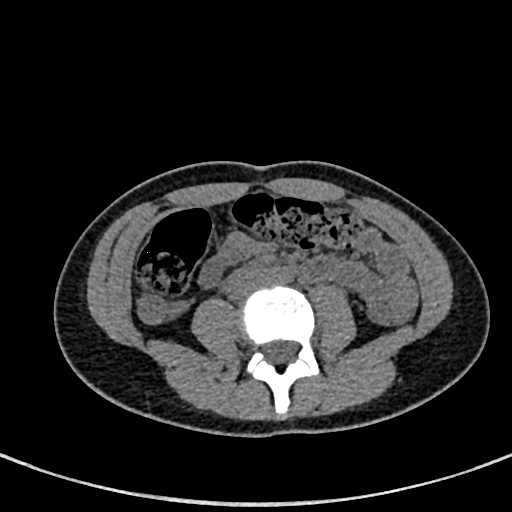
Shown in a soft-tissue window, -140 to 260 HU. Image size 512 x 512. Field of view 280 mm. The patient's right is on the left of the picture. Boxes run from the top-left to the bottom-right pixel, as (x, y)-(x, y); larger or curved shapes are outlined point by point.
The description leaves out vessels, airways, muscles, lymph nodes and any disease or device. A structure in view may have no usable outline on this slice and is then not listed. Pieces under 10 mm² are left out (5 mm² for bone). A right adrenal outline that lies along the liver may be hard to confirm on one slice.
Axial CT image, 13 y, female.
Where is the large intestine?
Outline (189, 207) (207, 208) (214, 223) (211, 245) (195, 266) (184, 294) (185, 297) (195, 298) (195, 301) (186, 313) (172, 321) (162, 325) (146, 324) (136, 312) (136, 299) (142, 293) (134, 272) (136, 256) (159, 219); outline (254, 191) (347, 207) (362, 218) (362, 230) (353, 248) (346, 254) (301, 253) (249, 232) (232, 218) (230, 210) (235, 200); outline (416, 305) (418, 307) (415, 314) (411, 319) (405, 323) (384, 324) (373, 321) (369, 317) (369, 315) (371, 314) (376, 314) (385, 317) (397, 317) (404, 314).
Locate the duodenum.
Outline (268, 255) (271, 256) (270, 260) (265, 267) (255, 275) (225, 291) (218, 291) (219, 283) (227, 275) (254, 258).
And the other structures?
Small intestine: outline (233, 230) (243, 232) (253, 239) (273, 244) (277, 249) (250, 257) (236, 265) (213, 285) (206, 288) (199, 287) (196, 284) (196, 278) (202, 263) (207, 257) (217, 252) (227, 235); outline (368, 226) (380, 230) (398, 246) (406, 257) (417, 284) (416, 301) (398, 314) (371, 310) (349, 287) (335, 282) (308, 279) (292, 266) (304, 258) (356, 258) (358, 241)
Skeleton: outline (276, 286) (295, 290) (309, 304) (313, 314) (313, 329) (308, 341) (318, 369) (316, 374) (298, 377) (290, 384) (287, 391) (289, 403) (283, 413) (276, 411) (274, 392) (269, 384) (255, 378) (248, 370) (248, 364) (256, 353) (260, 353) (261, 359) (281, 375) (299, 358) (303, 346) (298, 341) (281, 338) (256, 343) (249, 336) (244, 321) (244, 308) (248, 299) (257, 291) (270, 290)
Outer skin contour: outline (298, 160) (336, 164) (383, 184) (433, 217) (467, 252) (483, 280) (489, 304) (487, 338) (467, 372) (429, 401) (374, 424) (335, 432) (267, 437) (216, 435) (155, 421) (115, 405) (84, 383) (61, 351) (54, 327) (53, 307) (64, 263) (94, 218) (134, 186) (181, 166) (210, 161) (274, 164)